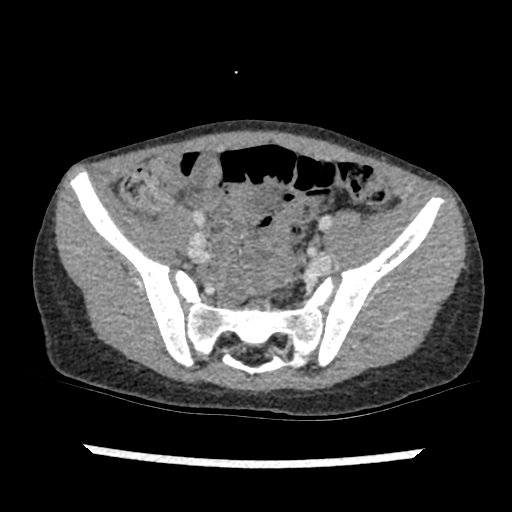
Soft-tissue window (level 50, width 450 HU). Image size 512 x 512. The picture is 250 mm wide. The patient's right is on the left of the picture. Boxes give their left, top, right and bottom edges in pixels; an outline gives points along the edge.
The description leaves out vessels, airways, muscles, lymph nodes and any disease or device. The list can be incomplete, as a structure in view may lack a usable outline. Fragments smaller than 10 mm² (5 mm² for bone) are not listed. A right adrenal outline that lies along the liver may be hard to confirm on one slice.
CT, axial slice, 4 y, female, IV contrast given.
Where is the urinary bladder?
Outline (271, 184) (277, 185) (280, 189) (280, 196) (276, 203) (266, 211) (260, 213) (249, 212) (244, 202) (247, 192) (254, 187); 2.0 cm².
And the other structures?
- Large intestine: outline (140, 164) (145, 165) (156, 176) (161, 188) (174, 198) (172, 204) (163, 211) (158, 213) (144, 213) (138, 211) (130, 207) (123, 200) (120, 194) (120, 179) (128, 171); outline (308, 200) (315, 200) (320, 202) (322, 205) (321, 208) (318, 213) (306, 225) (305, 235) (298, 241) (291, 241) (287, 232) (288, 225) (296, 216) (300, 207); outline (337, 161) (357, 161) (372, 164) (382, 175) (387, 184) (390, 192) (389, 199) (373, 205) (360, 205) (354, 203) (349, 198) (346, 190) (337, 180); 10.6 cm²
- Small intestine: outline (265, 143) (278, 143) (315, 158) (332, 160) (336, 168) (337, 191) (325, 201) (304, 200) (285, 227) (295, 255) (295, 278) (291, 287) (222, 304) (218, 301) (210, 268) (206, 211) (187, 205) (168, 191) (147, 163) (159, 154) (176, 150) (218, 150) with a hole (265, 183) (281, 186) (280, 201) (269, 212) (249, 214) (243, 207) (243, 195) (249, 188); 38.6 cm²
- Bones: outline (84, 171) (99, 201) (122, 235) (147, 258) (169, 268) (168, 278) (184, 315) (184, 331) (191, 365) (179, 362) (170, 354) (140, 273) (96, 230) (82, 209) (70, 182); outline (178, 271) (186, 274) (194, 283) (202, 304) (233, 311) (301, 309) (329, 277) (333, 286) (331, 293) (317, 307) (323, 324) (319, 341) (312, 350) (301, 356) (304, 363) (296, 366) (289, 363) (297, 352) (293, 339) (290, 334) (282, 331) (273, 332) (262, 342) (252, 343) (227, 329) (215, 338) (207, 353) (199, 351) (188, 336) (188, 315) (193, 303) (188, 302) (179, 292) (175, 279); outline (226, 354) (228, 354) (233, 359) (250, 368) (258, 368) (270, 362) (274, 358) (274, 356) (279, 358) (286, 365) (283, 365) (273, 370) (263, 372) (255, 371) (250, 373) (225, 363) (223, 361) (223, 358); outline (433, 197) (439, 197) (443, 202) (425, 237) (405, 259) (372, 286) (337, 353) (328, 363) (321, 365) (318, 355) (325, 322) (329, 307) (342, 281) (342, 272) (358, 268) (377, 257) (396, 240)
- Skin surface: outline (243, 119) (294, 122) (332, 130) (423, 168) (456, 192) (473, 225) (484, 276) (484, 308) (477, 344) (469, 363) (456, 378) (381, 407) (340, 415) (295, 416) (156, 403) (71, 379) (52, 365) (46, 352) (34, 296) (32, 265) (46, 209) (63, 176) (75, 164) (96, 154) (194, 126)